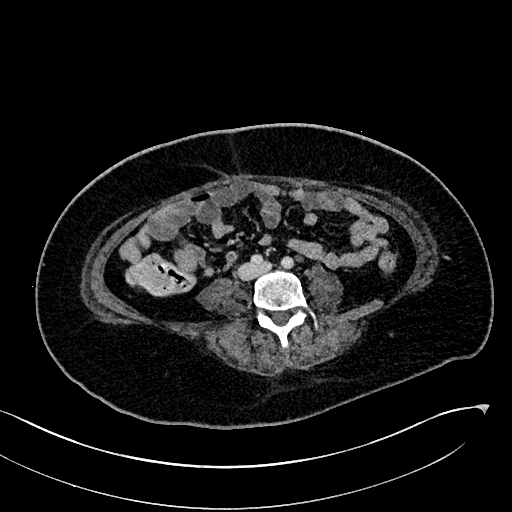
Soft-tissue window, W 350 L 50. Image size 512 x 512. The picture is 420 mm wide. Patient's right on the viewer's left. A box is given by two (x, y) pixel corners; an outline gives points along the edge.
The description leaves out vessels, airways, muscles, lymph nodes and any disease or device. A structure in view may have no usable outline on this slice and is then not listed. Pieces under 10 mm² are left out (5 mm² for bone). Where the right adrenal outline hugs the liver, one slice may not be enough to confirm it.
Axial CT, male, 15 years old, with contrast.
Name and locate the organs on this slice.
Small intestine: outline (241, 178) (283, 189) (331, 190) (350, 197) (387, 219) (389, 229) (379, 235) (388, 238) (390, 244) (379, 250) (375, 260) (369, 260) (362, 267) (341, 266) (332, 270) (290, 249) (286, 242) (288, 239) (318, 242) (326, 252) (334, 252) (338, 256) (344, 254) (351, 249) (348, 228) (357, 220) (355, 215) (345, 209) (333, 212) (313, 208) (317, 221) (307, 224) (303, 222) (305, 212) (297, 201) (277, 195) (274, 197) (282, 206) (282, 217) (274, 229) (269, 229) (260, 215) (260, 199) (250, 192) (221, 208) (223, 222) (233, 226) (234, 231) (217, 239) (210, 225) (194, 219) (179, 229) (186, 238) (206, 250) (207, 262) (214, 270) (210, 276) (206, 276) (200, 267) (194, 272) (180, 270) (172, 252) (176, 245) (171, 240) (152, 240) (134, 263) (120, 257) (118, 248) (154, 212); (225, 250)-(237, 262); (258, 233)-(272, 245)
Large intestine: (124, 253)-(197, 296); (378, 249)-(399, 275)
Bones: (253, 272)-(306, 309); outline (298, 312) (301, 312) (305, 315) (304, 320) (300, 324) (294, 326) (287, 333) (287, 344) (285, 346) (282, 345) (279, 336) (275, 332) (266, 327) (261, 326) (258, 321) (258, 316) (261, 314) (268, 317) (275, 325) (282, 327) (289, 321) (291, 317)
Skin surface: outline (280, 122) (318, 124) (371, 138) (413, 158) (448, 188) (471, 219) (491, 272) (493, 318) (482, 348) (471, 357) (450, 361) (311, 417) (264, 427) (211, 429) (152, 423) (122, 413) (85, 391) (65, 375) (50, 355) (36, 316) (38, 265) (46, 241) (66, 206) (99, 174) (141, 150) (201, 132)